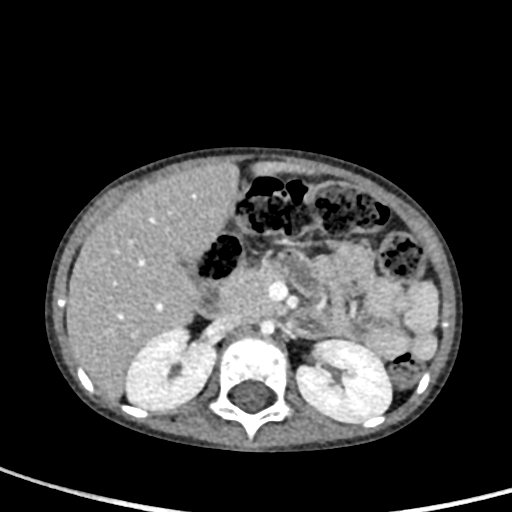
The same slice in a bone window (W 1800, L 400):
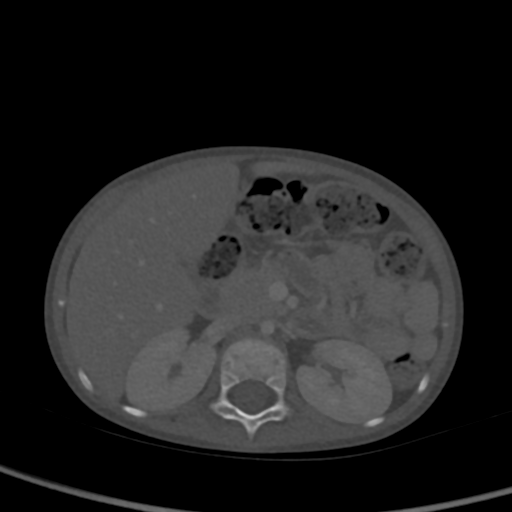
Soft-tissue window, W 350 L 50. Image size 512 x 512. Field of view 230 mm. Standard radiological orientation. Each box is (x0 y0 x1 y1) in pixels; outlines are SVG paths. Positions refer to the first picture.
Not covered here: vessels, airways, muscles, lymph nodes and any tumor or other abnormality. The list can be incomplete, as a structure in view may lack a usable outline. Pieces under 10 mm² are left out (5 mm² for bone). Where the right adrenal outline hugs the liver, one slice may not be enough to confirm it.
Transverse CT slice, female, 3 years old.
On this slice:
Spinal canal: outline M247 380L260 382L267 388L269 393L267 401L264 406L255 411H249L241 408L235 403L233 399L234 388L240 383Z
Liver: outline M225 162H233L239 175L235 195L223 222L192 257L177 253L173 258L177 268L195 284L193 318L184 325L162 329L142 343L127 364L119 397L112 400L80 365L68 338V287L78 253L94 226L139 189L172 174Z; outline M257 161L290 162L313 168L317 170L318 173L302 174L281 171H251L248 168V166Z; 45.6 cm²
Gallbladder: (175 255 195 271)
Pancreas: outline M253 269H269L277 274L278 278L269 285L266 292L272 300L286 304L290 308L289 311L282 314L254 316L242 313L233 307L230 300L232 286L242 275Z; 3.9 cm²
Duodenum: outline M243 261L246 263V268L235 279L229 289L228 300L234 312L221 315L214 319H206L201 316L195 308L196 294L200 282L203 280L216 282L226 280L234 273L240 263Z; outline M302 306L314 307L326 314L329 319L330 328L328 334L325 337L318 339H307L297 335L288 326L287 319L289 315L294 310Z; 5.2 cm²
Small intestine: outline M347 240L370 248L374 271L405 289L426 279L435 284L439 303L433 331L436 347L431 357L424 359L409 347L383 359L357 340L331 336L332 321L325 310L330 295L324 292L319 302L314 304L273 263L274 257L287 248L315 258Z; 22.1 cm²
Large intestine: outline M223 229L234 230L240 234L244 244V252L233 271L226 278L214 280L200 277L195 272L197 269L195 258L214 235Z; outline M262 173L300 178L312 185L331 179L356 184L389 204L392 209L390 220L381 230L363 234L326 236L306 232L288 239L275 234L248 235L235 226L229 214L245 179Z; outline M389 230L406 231L413 235L423 246L426 254V265L423 274L417 281L413 283L397 281L386 276L380 269L377 261L378 247L382 238Z; outline M406 350H411L417 357L427 364V367L420 379L413 386L405 390H398L394 388L392 384V380L386 368V362L392 356Z; 27.0 cm²
Right kidney: outline M173 328L188 330V348L206 342L215 349L216 359L211 373L194 397L173 409L157 412L138 407L126 396L125 378L128 368L150 338Z; 11.1 cm²
Left kidney: outline M329 339L354 342L379 358L392 388L391 402L383 413L359 423L340 421L326 415L301 395L295 378L296 370L301 365L323 372L344 388L342 370L316 359L311 352L315 344Z; 11.6 cm²
Bones: (79 371 91 389); (124 406 144 417); outline M245 339L258 340L271 345L281 353L285 363L282 399L287 407V413L278 420L264 422L251 434L239 421L227 419L212 408L221 393L220 376L224 354L233 344Z with a hole M246 379L263 381L277 393L278 400L272 406L255 414H248L237 408L225 395L230 387Z; (366 418 381 426); (418 376 428 391)
Skin surface: outline M236 146L315 152L367 168L408 194L442 234L453 257L461 288L459 346L453 366L438 394L422 413L397 431L365 444L324 451L252 453L197 447L146 435L104 417L75 393L60 371L46 332V287L57 247L76 215L105 186L138 167L193 150Z